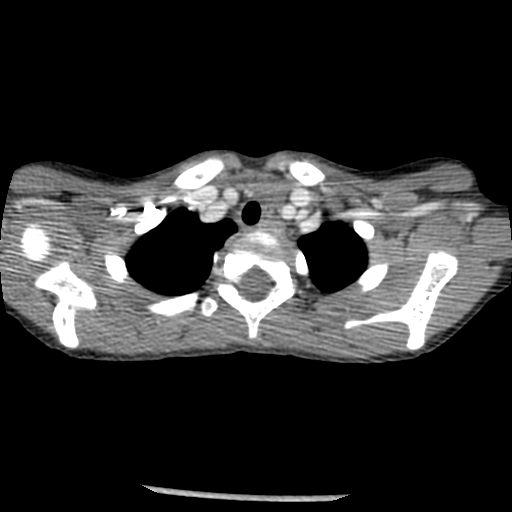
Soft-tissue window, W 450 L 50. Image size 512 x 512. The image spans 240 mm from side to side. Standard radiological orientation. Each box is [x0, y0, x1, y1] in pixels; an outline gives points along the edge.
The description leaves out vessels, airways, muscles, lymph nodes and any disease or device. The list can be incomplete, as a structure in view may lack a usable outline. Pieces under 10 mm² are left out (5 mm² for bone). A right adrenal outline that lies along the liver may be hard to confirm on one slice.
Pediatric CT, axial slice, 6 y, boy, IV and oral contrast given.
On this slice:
Spinal canal: [240, 268, 272, 302]
Right lung: outline 178,208 195,213 204,224 227,218 235,224 236,230 213,252 209,273 198,288 179,295 166,295 137,281 128,270 126,256 143,235
Left lung: outline 336,220 347,224 362,240 367,252 367,263 360,275 351,283 335,291 324,292 313,283 306,258 298,246 298,240 315,231 325,221
Esophagus: [258, 216, 282, 232]
Bones: [21, 224, 49, 260]; outline 61,262 67,262 70,270 91,288 96,301 92,309 80,307 75,310 74,328 78,343 74,347 63,344 54,327 52,316 59,297 52,291 40,288 35,284 39,276; [105, 252, 126, 282]; [134, 209, 165, 234]; outline 189,294 195,294 197,296 194,305 190,309 186,309 173,315 156,313 152,311 149,307 164,300 173,299; outline 209,159 219,160 223,165 219,172 209,181 196,189 179,187 176,185 175,181 182,172 188,168; [202, 298, 217, 315]; [214, 254, 217, 261]; outline 235,250 250,251 260,254 265,257 263,258 265,260 284,262 289,268 293,285 293,294 259,320 254,337 249,335 249,327 245,317 219,294 217,288 220,284 229,284 243,299 255,303 264,300 269,295 276,286 276,281 257,264 243,272 237,281 228,279 223,274 225,257; [248, 231, 276, 246]; [290, 162, 324, 185]; [295, 252, 307, 274]; outline 439,251 453,256 457,261 457,269 439,291 426,324 423,343 419,347 411,349 407,346 410,332 408,325 402,321 361,323 348,328 345,326 351,320 364,321 380,313 400,309 408,301 416,286 429,254; [354, 220, 374, 239]; [359, 263, 387, 291]
Skin surface: outline 208,150 254,155 295,150 361,169 388,168 432,157 456,160 465,165 483,190 510,213 510,286 436,348 409,359 380,363 339,363 261,353 150,361 83,359 41,342 11,315 1,301 1,208 20,169 34,162 56,161 109,174 135,176 160,170